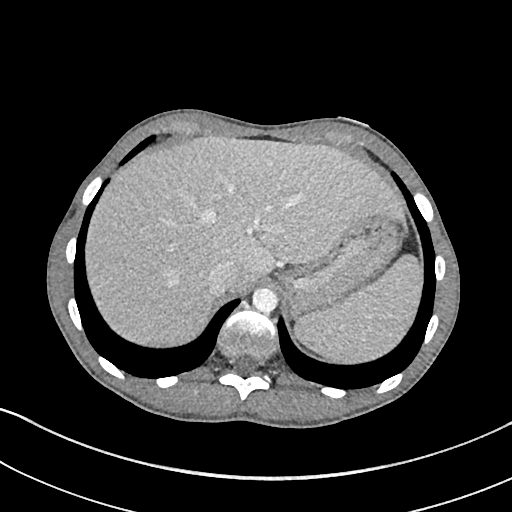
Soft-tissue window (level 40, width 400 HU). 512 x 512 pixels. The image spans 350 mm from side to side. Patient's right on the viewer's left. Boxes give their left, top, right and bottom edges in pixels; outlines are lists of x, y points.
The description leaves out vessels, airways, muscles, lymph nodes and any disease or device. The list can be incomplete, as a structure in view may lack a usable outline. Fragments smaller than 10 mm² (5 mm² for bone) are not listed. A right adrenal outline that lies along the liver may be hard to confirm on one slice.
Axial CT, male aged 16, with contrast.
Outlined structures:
- Right lung: outline (92, 203) (83, 244) (85, 279) (101, 319) (114, 334) (142, 348) (164, 350) (185, 346) (202, 335) (223, 306) (232, 301) (237, 302) (223, 320) (213, 348) (198, 365) (174, 375) (141, 377) (117, 367) (90, 342) (76, 302) (74, 261) (78, 235); outline (150, 138) (150, 141) (143, 148) (136, 153) (130, 155) (131, 152) (140, 143)
- Liver: outline (208, 136) (322, 144) (339, 149) (373, 169) (389, 185) (404, 213) (407, 233) (404, 226) (391, 217) (363, 217) (347, 226) (323, 256) (300, 264) (276, 260) (269, 272) (219, 295) (202, 327) (191, 339) (171, 346) (131, 341) (107, 322) (90, 289) (85, 254) (92, 215) (104, 191) (124, 167) (148, 153)
- Vertebral canal: left=234, top=355, right=257, bottom=376
- Stomach: outline (371, 217) (387, 218) (402, 228) (403, 240) (394, 259) (376, 276) (338, 299) (291, 317) (276, 272) (322, 259) (352, 224)
- Left lung: outline (396, 178) (411, 195) (425, 221) (433, 247) (435, 290) (431, 316) (423, 340) (405, 368) (372, 385) (345, 389) (306, 379) (292, 369) (282, 353) (278, 334) (280, 321) (295, 347) (309, 358) (326, 364) (354, 366) (372, 362) (391, 352) (403, 340) (416, 319) (424, 288) (424, 251) (418, 228)
- Spleen: outline (405, 254) (416, 258) (421, 286) (411, 324) (393, 347) (372, 359) (346, 362) (316, 353) (296, 337) (293, 327) (299, 318) (361, 290)
- Bone: left=66, top=239, right=75, bottom=261; outline (71, 300) (75, 302) (79, 314) (79, 328) (74, 324) (68, 310) (68, 304); outline (97, 178) (100, 180) (99, 188) (91, 200) (88, 203) (85, 203) (83, 201) (84, 192) (90, 183); left=99, top=358, right=121, bottom=377; left=157, top=376, right=177, bottom=387; outline (227, 374) (234, 374) (243, 379) (256, 376) (264, 380) (268, 386) (265, 389) (253, 389) (244, 398) (242, 398) (234, 386) (221, 382) (220, 379); outline (245, 310) (257, 312) (266, 317) (273, 325) (273, 333) (268, 329) (253, 331) (246, 323) (240, 323) (238, 321) (230, 325) (227, 324) (230, 317) (238, 312); left=322, top=388, right=344, bottom=397; outline (398, 374) (401, 376) (401, 379) (397, 385) (383, 392) (378, 391) (380, 385) (385, 380); left=415, top=194, right=432, bottom=220; left=425, top=316, right=437, bottom=341; left=436, top=257, right=445, bottom=279
- Body surface (skin): outline (186, 108) (254, 124) (349, 118) (380, 133) (404, 155) (429, 192) (455, 254) (459, 303) (453, 327) (442, 348) (421, 377) (402, 395) (366, 413) (317, 427) (276, 427) (251, 421) (184, 421) (152, 413) (129, 402) (96, 380) (79, 362) (54, 318) (48, 299) (46, 270) (54, 236) (83, 181) (129, 130) (162, 112)